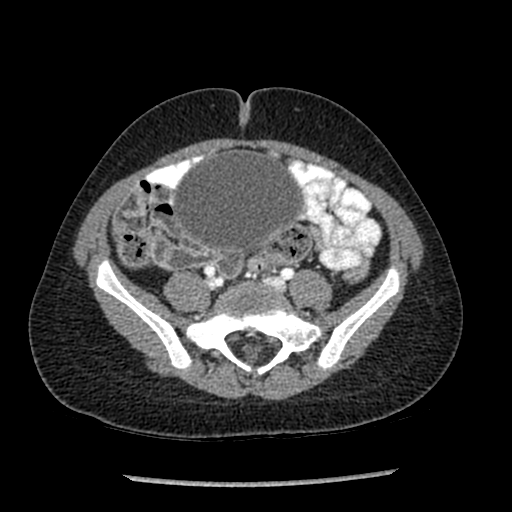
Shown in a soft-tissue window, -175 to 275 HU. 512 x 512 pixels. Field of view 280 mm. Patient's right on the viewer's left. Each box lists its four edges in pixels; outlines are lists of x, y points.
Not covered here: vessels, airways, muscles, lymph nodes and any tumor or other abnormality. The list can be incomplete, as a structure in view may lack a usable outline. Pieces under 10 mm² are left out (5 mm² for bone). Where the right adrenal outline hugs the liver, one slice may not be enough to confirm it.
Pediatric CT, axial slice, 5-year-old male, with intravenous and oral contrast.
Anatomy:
- Small intestine: outline (194, 157) (198, 159) (183, 171) (172, 187) (173, 217) (178, 227) (194, 242) (214, 250) (241, 253) (243, 262) (239, 274) (233, 278) (223, 277) (212, 263) (180, 269) (164, 269) (152, 264) (139, 268) (125, 266) (116, 254) (112, 236) (112, 218) (117, 206) (150, 173); outline (284, 156) (307, 160) (335, 172) (371, 201) (369, 217) (380, 228) (380, 237) (371, 255) (353, 265) (334, 270) (320, 261) (318, 256) (323, 247) (322, 229) (302, 217) (305, 193)
- Urinary bladder: outline (230, 150) (256, 152) (277, 160) (288, 169) (301, 189) (303, 205) (297, 218) (255, 248) (221, 248) (202, 243) (182, 227) (175, 212) (174, 193) (186, 171) (212, 154)
- Large intestine: outline (300, 225) (313, 226) (319, 232) (320, 244) (317, 249) (302, 260) (289, 265) (270, 266) (263, 271) (255, 271) (248, 267) (247, 260) (249, 257) (261, 252) (268, 243) (284, 231); outline (366, 258) (369, 259) (369, 271) (367, 275) (358, 282) (351, 283) (346, 281) (342, 275) (343, 271) (356, 267)
- Bones: outline (104, 261) (107, 261) (117, 280) (137, 302) (159, 316) (172, 327) (179, 342) (191, 360) (188, 366) (181, 368) (173, 365) (166, 346) (157, 333) (127, 304) (101, 288) (96, 283) (98, 267); outline (278, 310) (317, 326) (320, 334) (305, 349) (292, 351) (285, 359) (260, 374) (258, 369) (268, 364) (281, 349) (282, 341) (279, 338) (250, 325) (231, 331) (224, 336) (223, 339) (230, 352) (235, 358) (250, 367) (248, 371) (233, 362) (220, 350) (214, 347) (206, 349) (199, 346) (186, 333) (192, 324) (204, 323) (222, 314) (241, 320) (245, 315) (272, 316); outline (391, 269) (394, 269) (397, 272) (399, 282) (398, 290) (358, 326) (344, 344) (339, 358) (331, 366) (325, 368) (322, 367) (318, 361) (335, 328) (370, 300) (380, 288)
- Skin surface: outline (274, 87) (311, 92) (350, 111) (383, 143) (416, 191) (441, 236) (461, 297) (461, 334) (447, 369) (424, 396) (406, 409) (353, 429) (321, 435) (165, 439) (121, 431) (67, 408) (54, 397) (40, 377) (30, 347) (28, 322) (32, 299) (58, 229) (85, 180) (111, 144) (134, 120) (169, 98) (203, 88) (248, 93)